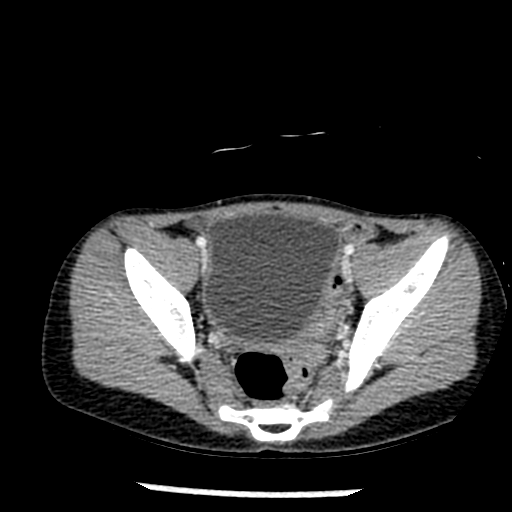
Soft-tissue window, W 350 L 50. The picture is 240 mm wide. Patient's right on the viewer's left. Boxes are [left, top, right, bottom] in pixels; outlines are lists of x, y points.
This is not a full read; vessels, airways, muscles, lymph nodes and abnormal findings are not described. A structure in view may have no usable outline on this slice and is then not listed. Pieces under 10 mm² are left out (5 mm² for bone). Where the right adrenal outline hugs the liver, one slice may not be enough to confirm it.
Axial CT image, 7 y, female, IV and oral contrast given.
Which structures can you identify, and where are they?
| Organ or tissue | Where |
|---|---|
| Urinary bladder | outline 267,212 289,213 331,224 341,234 341,246 325,283 320,307 310,323 289,337 251,341 223,333 206,313 204,286 211,257 206,228 221,218 |
| Rectum | outline 247,349 277,351 283,356 289,371 291,384 290,391 284,399 273,403 260,404 245,398 240,393 234,380 232,366 237,355 |
| Large intestine | outline 336,265 341,270 345,283 327,336 323,356 307,382 300,387 296,387 286,351 289,344 296,337 310,330 318,321 322,312 328,283; outline 349,219 359,219 368,222 373,225 377,231 369,239 359,243 348,243 346,241 344,231 342,229 342,224 |
| Skeleton | outline 129,248 142,255 188,303 195,342 194,354 189,360 181,359 183,356 161,334 136,299 125,269 124,258; outline 327,400 331,400 331,405 327,411 328,418 324,421 313,421 303,425 295,437 289,440 258,440 246,425 235,421 224,420 220,417 219,413 220,408 224,405 237,411 245,411 255,408 279,408 284,404 290,404 300,412 305,413 310,412 with a hole 259,423 290,423 292,425 284,432 271,434 261,430 258,427; outline 444,236 447,239 447,249 432,284 401,321 396,329 397,333 393,334 381,354 374,359 362,381 347,391 349,352 366,304 394,286 427,249 |
| Outer skin contour | outline 255,193 309,195 385,213 441,214 456,220 473,234 499,276 506,307 487,363 470,394 450,419 406,439 343,453 222,453 172,445 132,433 70,409 52,395 41,368 42,332 50,292 68,252 90,228 125,209 175,208 |